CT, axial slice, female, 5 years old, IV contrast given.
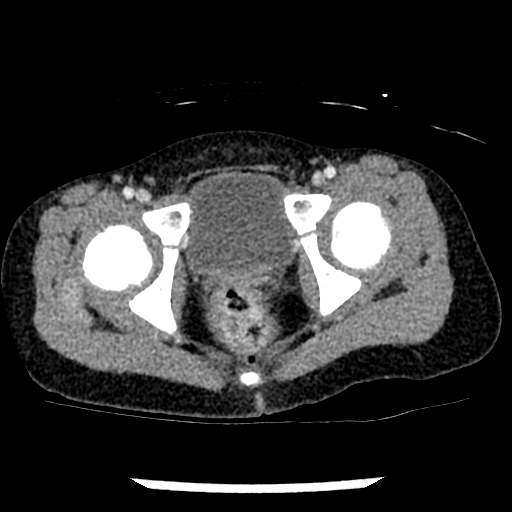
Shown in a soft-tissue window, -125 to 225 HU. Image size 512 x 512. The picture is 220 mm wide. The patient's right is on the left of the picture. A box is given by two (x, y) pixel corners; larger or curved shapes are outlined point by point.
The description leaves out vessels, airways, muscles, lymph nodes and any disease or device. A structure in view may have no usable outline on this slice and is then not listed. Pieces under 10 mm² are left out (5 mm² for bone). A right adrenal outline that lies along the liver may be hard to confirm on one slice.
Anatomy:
- Bladder: outline (227, 173) (260, 174) (278, 180) (287, 188) (283, 210) (291, 229) (291, 251) (286, 265) (203, 275) (191, 270) (186, 254) (190, 239) (190, 192) (200, 182)
- Rectum: outline (232, 280) (246, 281) (255, 288) (270, 326) (269, 340) (263, 356) (253, 365) (243, 363) (231, 350) (221, 344) (208, 326) (208, 305) (213, 291) (224, 282)
- Uterus with cervix: (236, 270)-(254, 281)
- Head of the right femur: outline (115, 225) (125, 225) (136, 230) (144, 239) (151, 255) (151, 267) (147, 276) (135, 287) (124, 291) (100, 289) (87, 279) (82, 270) (89, 242) (100, 231)
- Head of the left femur: outline (352, 202) (377, 204) (391, 231) (391, 241) (387, 252) (382, 261) (372, 269) (362, 270) (348, 267) (336, 258) (330, 248) (332, 220) (345, 205)
- Remaining bones: outline (164, 248) (177, 250) (177, 259) (174, 266) (170, 291) (170, 306) (175, 322) (175, 329) (171, 333) (156, 327) (133, 312) (129, 306) (130, 300) (150, 286) (159, 275) (163, 267); outline (179, 203) (186, 203) (190, 210) (188, 226) (176, 245) (164, 245) (161, 238) (146, 225) (142, 216) (145, 212) (151, 212) (153, 210); (241, 372)-(258, 384); outline (291, 194) (322, 194) (330, 198) (331, 201) (329, 207) (315, 223) (315, 228) (313, 230) (299, 234) (289, 220) (285, 210) (284, 199) (286, 196); outline (313, 233) (316, 235) (317, 247) (321, 257) (336, 270) (340, 270) (357, 278) (361, 283) (357, 291) (334, 310) (325, 315) (320, 311) (320, 296) (317, 279) (310, 260) (300, 242) (302, 238)
- Body surface (skin): outline (230, 130) (272, 132) (336, 148) (382, 150) (416, 161) (440, 176) (459, 200) (497, 289) (500, 323) (489, 350) (477, 361) (435, 377) (371, 381) (317, 403) (274, 415) (243, 419) (181, 417) (101, 407) (66, 399) (41, 386) (22, 358) (1, 303) (4, 299) (1, 245) (17, 218) (38, 197) (67, 182) (123, 166) (185, 138)